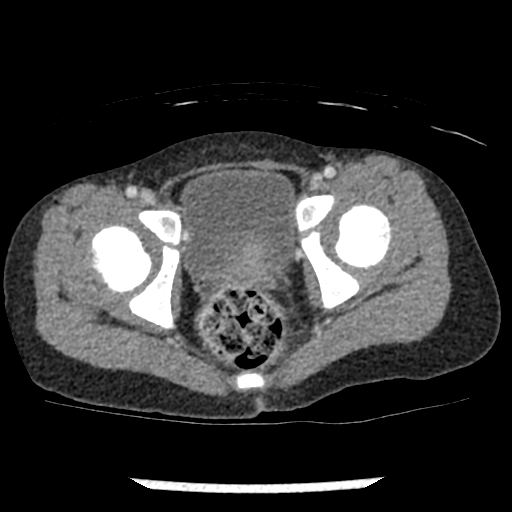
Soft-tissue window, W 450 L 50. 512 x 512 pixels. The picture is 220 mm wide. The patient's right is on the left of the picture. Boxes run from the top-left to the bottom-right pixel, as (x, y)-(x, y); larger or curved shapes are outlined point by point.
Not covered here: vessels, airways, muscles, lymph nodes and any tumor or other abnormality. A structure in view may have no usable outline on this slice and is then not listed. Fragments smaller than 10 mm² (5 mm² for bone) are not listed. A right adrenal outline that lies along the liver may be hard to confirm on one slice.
Axial CT image, girl aged 5, contrast-enhanced.
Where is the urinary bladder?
Outline (234, 170) (272, 173) (289, 182) (295, 216) (293, 248) (284, 255) (249, 242) (234, 260) (215, 271) (191, 269) (186, 262) (190, 242) (185, 211) (187, 186) (201, 174).
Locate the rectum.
Outline (230, 284) (249, 286) (263, 292) (283, 314) (286, 324) (283, 350) (278, 360) (268, 367) (239, 371) (225, 366) (209, 352) (196, 329) (197, 314) (218, 290).
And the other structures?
- Uterus and cervix: outline (250, 244) (260, 246) (265, 250) (266, 268) (262, 278) (257, 283) (252, 285) (243, 282) (226, 282) (220, 284) (216, 280) (214, 275) (220, 270) (234, 263)
- Right femoral head: outline (112, 225) (124, 226) (134, 231) (139, 237) (143, 249) (151, 257) (148, 276) (140, 285) (129, 291) (117, 292) (110, 289) (91, 262) (91, 239) (101, 229)
- Left femoral head: outline (357, 205) (367, 205) (378, 209) (384, 214) (389, 225) (387, 250) (377, 263) (369, 267) (357, 267) (346, 263) (340, 258) (335, 248) (340, 217) (350, 208)
- Other bones: outline (164, 246) (177, 250) (179, 254) (170, 292) (172, 325) (166, 328) (133, 313) (129, 306) (131, 299) (141, 293) (158, 274) (163, 261) (162, 250); outline (150, 210) (168, 210) (179, 216) (180, 238) (176, 244) (166, 242) (160, 239) (140, 220) (139, 214) (141, 212); (237, 373)-(263, 388); outline (322, 195) (330, 195) (333, 197) (333, 203) (331, 208) (318, 223) (312, 227) (309, 227) (301, 231) (299, 229) (296, 218) (296, 208) (298, 204) (306, 198); outline (313, 231) (319, 233) (319, 243) (324, 254) (356, 280) (359, 286) (358, 290) (353, 295) (330, 308) (324, 306) (316, 273) (301, 244) (302, 239) (307, 237)
- Skin surface: outline (231, 131) (263, 131) (324, 146) (380, 150) (411, 160) (439, 177) (461, 205) (497, 291) (499, 326) (488, 350) (472, 363) (434, 377) (367, 383) (344, 389) (300, 409) (245, 419) (198, 419) (113, 409) (68, 399) (41, 386) (22, 358) (1, 303) (1, 297) (4, 298) (1, 257) (20, 220) (43, 197) (73, 180) (133, 162) (189, 138)